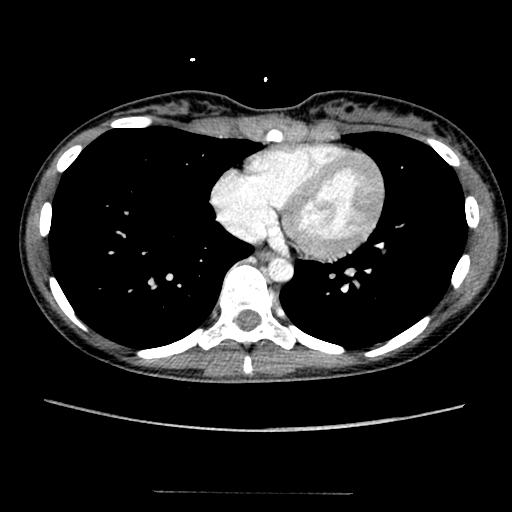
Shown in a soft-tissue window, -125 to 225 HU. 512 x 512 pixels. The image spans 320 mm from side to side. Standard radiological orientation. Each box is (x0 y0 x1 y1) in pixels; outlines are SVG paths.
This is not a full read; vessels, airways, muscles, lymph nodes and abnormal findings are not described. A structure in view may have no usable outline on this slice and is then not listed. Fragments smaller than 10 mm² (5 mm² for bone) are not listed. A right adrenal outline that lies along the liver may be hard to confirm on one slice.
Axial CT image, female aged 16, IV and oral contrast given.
Structures:
[{"structure": "spinal canal", "location": ["outline M242 310H252L259 316V322L252 329L245 330L237 325L236 316Z"]},
{"structure": "right lung", "location": ["outline M155 127L173 128L218 140H248L258 145L221 173L211 186L207 199L213 219L228 234L248 244L252 251L227 268L211 310L186 335L153 347H131L91 327L66 296L54 272L50 252L52 206L64 173L95 140L118 128Z with a hole M114 229H120L128 236L124 239L115 234Z with a hole M169 271L174 279L166 282L163 277Z with a hole M151 275L160 284L152 292L145 282Z"]},
{"structure": "left lung", "location": ["outline M369 132L396 134L429 147L455 173L463 195L467 229L449 282L439 300L424 315L386 339L366 345H341L301 329L288 316L280 293L294 277L298 261L335 264L352 255L374 233L386 200L384 176L371 155L345 139L350 134Z with a hole M408 219L409 221L401 229L393 228L397 223Z with a hole M381 240L388 248L383 255L371 246Z with a hole M348 265L358 270L356 276L362 287L358 292L351 284L350 290L343 294L339 290L341 272Z with a hole M331 271L338 274L333 280L327 278Z"]},
{"structure": "heart", "location": ["outline M294 142L329 143L357 150L367 156L380 172L383 196L377 221L368 236L341 257L317 259L250 243L229 231L214 214L210 194L224 173L260 150Z"]},
{"structure": "esophagus", "location": ["(255 250 275 261)"]},
{"structure": "right breast", "location": ["outline M181 91H202L217 94L231 100L235 104V108L229 113L195 119L156 114H138L106 119L103 117L106 113L124 104Z"]},
{"structure": "left breast", "location": ["outline M329 91L374 94L430 110L451 122L470 138L474 151L467 156L439 139L402 127L333 121L311 115L306 109L307 100L316 94Z"]},
{"structure": "skeleton", "location": ["outline M45 203H48L50 205L51 218L47 233L45 235H42L39 230V218L41 209Z", "outline M51 278H53L57 282L70 305L75 318L85 329H83L72 321L59 306L53 296L50 287Z", "outline M76 145L80 146L81 148L76 157L62 171L58 170L57 162L60 157L67 150Z", "outline M130 117H144L147 118L149 122L146 125L139 127H114L111 124L118 119Z", "outline M241 265L255 268L264 277L268 293L272 296L271 315L281 326L288 329L294 326L309 336L341 347L343 351L338 354L322 352L308 347L297 338L289 349L268 338L256 341L225 338L207 349L197 342L169 356L144 358L138 354L142 350L181 340L198 329L203 333L209 330L222 313L220 299L225 279L234 267Z with a hole M246 308L255 310L262 320L257 327L247 332L232 321L240 310Z", "(243 356 252 372)", "(267 129 282 141)", "(278 309 283 315)", "outline M426 317L428 318V322L425 327L409 341L379 355H366L367 352L384 346L390 340Z", "outline M430 139L438 141L447 146L457 156L459 164L452 165L446 161L429 143L428 140Z", "outline M464 255L468 256L469 258L468 271L460 284L457 287H455L452 283V274L458 262Z", "outline M470 196L476 201L478 206L479 218L477 224L474 227L470 226L466 219V199Z"]},
{"structure": "outer skin contour", "location": ["outline M179 90L214 92L256 108L289 106L330 90H355L406 100L446 118L467 135L487 161L510 217V249L494 286L473 313L429 352L399 367L366 375L245 385L188 383L137 375L85 354L46 318L24 278L18 231L26 194L47 157L77 127L120 104Z"]}]